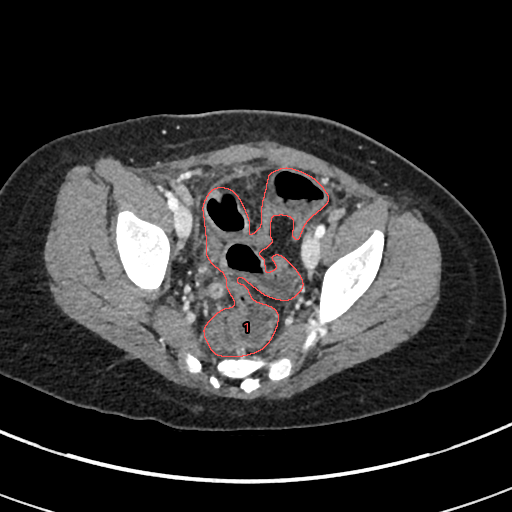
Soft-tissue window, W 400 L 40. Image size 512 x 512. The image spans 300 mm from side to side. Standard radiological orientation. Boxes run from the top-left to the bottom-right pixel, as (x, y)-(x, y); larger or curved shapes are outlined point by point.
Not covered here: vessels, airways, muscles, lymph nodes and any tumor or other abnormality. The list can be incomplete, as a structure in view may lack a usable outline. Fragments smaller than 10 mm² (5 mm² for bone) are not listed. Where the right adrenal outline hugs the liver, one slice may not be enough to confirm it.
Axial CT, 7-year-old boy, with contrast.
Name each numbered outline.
1: large intestine
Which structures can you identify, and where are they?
Large intestine: outline (286, 167) (314, 178) (327, 193) (328, 201) (306, 222) (298, 239) (292, 236) (293, 220) (286, 215) (274, 215) (270, 222) (272, 242) (259, 254) (264, 259) (267, 272) (276, 267) (273, 255) (284, 257) (300, 275) (302, 288) (291, 299) (280, 300) (264, 295) (239, 277) (237, 281) (248, 289) (254, 300) (276, 310) (277, 326) (269, 342) (254, 353) (217, 355) (210, 349) (203, 330) (217, 312) (231, 307) (234, 301) (223, 273) (206, 255) (204, 200) (214, 188) (232, 190) (245, 209) (251, 234) (261, 223) (268, 175); 43.2 cm². The bones are at outline (123, 211) (130, 211) (139, 219) (159, 227) (168, 240) (168, 261) (163, 278) (156, 288) (141, 288) (130, 279) (123, 266) (116, 241) (118, 215); (187, 355)-(200, 371); (210, 377)-(219, 387); outline (240, 359) (260, 361) (263, 363) (258, 368) (242, 377) (233, 377) (227, 375) (218, 368) (218, 365) (224, 360); (241, 379)-(258, 392); outline (283, 359) (287, 359) (289, 361) (289, 373) (282, 378) (272, 379) (269, 376) (271, 365); (305, 330)-(315, 347); outline (375, 230) (383, 234) (383, 247) (374, 278) (366, 290) (343, 313) (332, 320) (321, 323) (319, 306) (325, 273) (340, 258) (363, 244). Skin surface: outline (237, 108) (309, 113) (346, 124) (418, 166) (471, 213) (495, 250) (509, 304) (501, 339) (484, 366) (456, 385) (412, 405) (379, 415) (303, 429) (216, 433) (178, 431) (151, 421) (78, 409) (21, 383) (1, 379) (1, 183) (31, 153) (66, 134) (147, 115) (195, 114).